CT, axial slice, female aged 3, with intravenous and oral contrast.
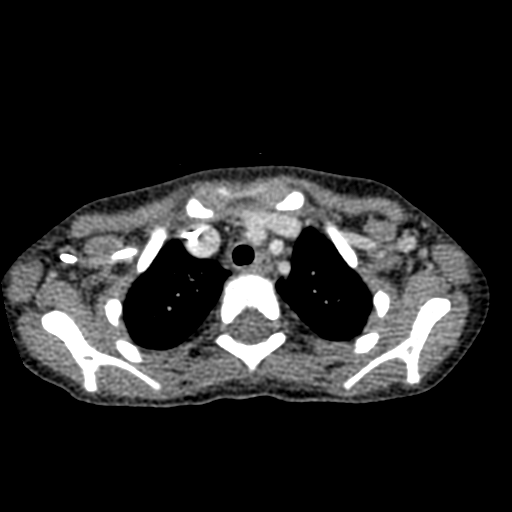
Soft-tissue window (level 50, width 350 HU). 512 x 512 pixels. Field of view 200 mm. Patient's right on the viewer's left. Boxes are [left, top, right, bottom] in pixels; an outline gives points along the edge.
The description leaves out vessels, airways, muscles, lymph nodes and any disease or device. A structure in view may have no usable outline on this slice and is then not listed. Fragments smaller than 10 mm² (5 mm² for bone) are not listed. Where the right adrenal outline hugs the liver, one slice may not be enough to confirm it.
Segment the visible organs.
- Spinal canal: [234, 313, 266, 341]
- Right lung: outline 175,241 192,261 209,260 228,273 221,283 217,299 184,339 162,349 146,347 135,341 130,333 125,319 125,303 137,280 159,253; about 10.6 cm² on this slice
- Left lung: outline 309,228 333,246 369,294 371,304 365,320 359,331 347,339 328,339 318,334 276,287 278,281 287,280 290,276 294,247 301,234; about 9.7 cm² on this slice
- Esophagus: [249, 253, 273, 275]
- Skeleton: outline 54,311 64,313 71,319 91,348 101,354 121,360 133,366 139,372 157,383 159,387 157,389 154,388 128,369 115,364 101,363 93,372 95,389 88,390 84,385 85,378 83,368 76,361 64,341 49,332 42,325 43,316; [105, 300, 121, 325]; [117, 340, 140, 362]; [137, 229, 165, 270]; [186, 199, 212, 218]; outline 276,333 281,333 284,336 283,342 264,356 252,369 241,358 222,347 216,341 219,337 227,335 237,343 244,345 255,345 265,342; [221, 275, 278, 322]; [276, 192, 303, 210]; [328, 227, 357, 266]; outline 433,298 446,299 450,307 448,311 433,324 419,351 417,359 418,380 414,382 408,381 407,363 401,357 396,356 381,361 349,387 346,387 344,385 345,383 370,362 396,348 411,336 413,324 422,306; [356, 333, 377, 353]; [374, 292, 389, 316]
- Outer skin contour: outline 260,164 301,166 384,184 432,218 475,261 487,284 489,300 485,319 467,352 438,383 414,395 373,403 229,399 183,407 112,407 73,397 39,377 26,364 1,309 1,305 5,305 1,272 35,240 78,208 100,198 200,170